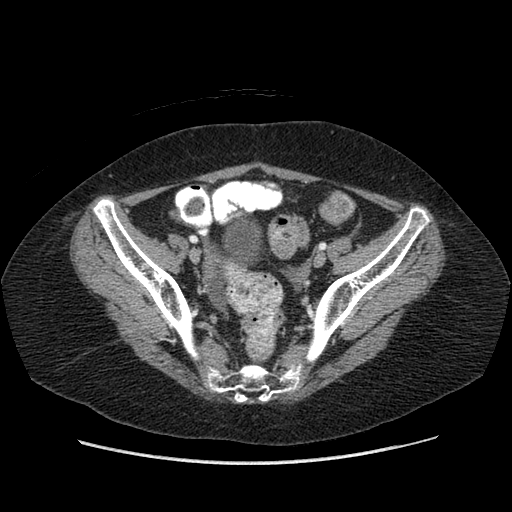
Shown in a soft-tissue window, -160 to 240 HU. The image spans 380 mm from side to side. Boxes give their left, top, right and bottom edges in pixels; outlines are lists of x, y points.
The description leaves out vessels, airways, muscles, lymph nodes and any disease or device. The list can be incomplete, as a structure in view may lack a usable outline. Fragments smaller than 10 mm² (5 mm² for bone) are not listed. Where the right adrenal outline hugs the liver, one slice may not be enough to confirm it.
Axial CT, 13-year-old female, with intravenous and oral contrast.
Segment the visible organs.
Large intestine: left=170, top=183, right=212, bottom=237; outline (224, 259) (235, 260) (247, 270) (271, 274) (281, 285) (283, 295) (280, 307) (284, 319) (276, 330) (274, 353) (267, 361) (253, 361) (244, 351) (238, 314) (227, 296) (227, 284) (221, 268); left=268, top=213, right=310, bottom=259; left=317, top=191, right=356, bottom=226. Small intestine at left=212, top=179, right=282, bottom=223. Urinary bladder at left=223, top=217, right=261, bottom=261. The bones are at outline (103, 199) (113, 203) (116, 217) (132, 241) (177, 284) (192, 315) (190, 333) (195, 355) (187, 349) (182, 337) (164, 316) (145, 286) (118, 257) (94, 210); outline (246, 366) (259, 366) (273, 376) (282, 376) (290, 370) (296, 372) (299, 367) (297, 373) (299, 379) (298, 387) (294, 390) (274, 392) (265, 400) (260, 399) (262, 395) (267, 396) (270, 393) (266, 391) (265, 388) (259, 391) (252, 391) (249, 389) (244, 391) (239, 387) (235, 389) (227, 389) (225, 391) (210, 389) (207, 379) (212, 370) (215, 370) (222, 376) (232, 371) (235, 372) (241, 370); left=235, top=394, right=246, bottom=401; outline (414, 208) (423, 210) (428, 221) (416, 235) (401, 261) (390, 274) (373, 285) (356, 302) (343, 322) (329, 335) (320, 353) (313, 359) (309, 359) (307, 356) (314, 340) (316, 311) (328, 288) (336, 280) (357, 271) (375, 259) (400, 232) (410, 211). Skin surface at outline (294, 120) (316, 120) (344, 126) (397, 150) (433, 178) (488, 240) (509, 276) (510, 292) (493, 349) (478, 377) (399, 419) (363, 433) (294, 447) (180, 439) (148, 433) (111, 421) (36, 382) (18, 349) (1, 292) (1, 275) (36, 222) (87, 178) (131, 150) (166, 134) (208, 124) (263, 124).